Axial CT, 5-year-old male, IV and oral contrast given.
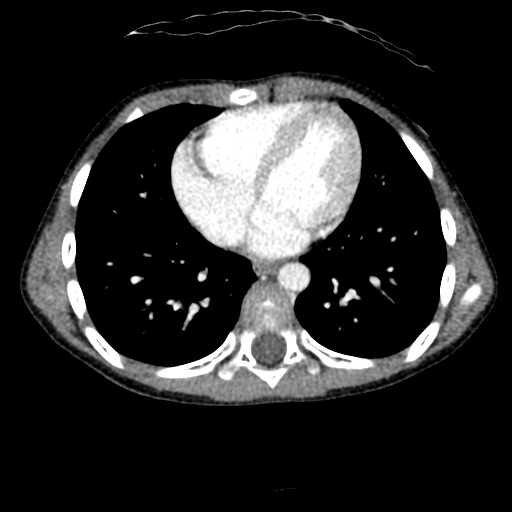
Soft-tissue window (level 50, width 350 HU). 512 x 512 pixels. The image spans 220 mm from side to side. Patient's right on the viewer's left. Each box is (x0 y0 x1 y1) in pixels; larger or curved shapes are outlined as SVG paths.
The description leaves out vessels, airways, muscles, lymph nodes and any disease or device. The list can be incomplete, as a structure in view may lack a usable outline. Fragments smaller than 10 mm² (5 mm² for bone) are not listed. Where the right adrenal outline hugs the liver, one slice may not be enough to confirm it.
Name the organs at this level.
Right lung, heart, spinal canal, esophagus and left lung.
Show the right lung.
Outline M177 105L205 106L216 112L193 126L175 146L169 163L173 198L188 225L208 243L248 262L253 279L241 297L233 325L213 350L182 362L158 363L119 351L99 330L80 283L76 229L86 183L111 139L126 125Z with a hole M205 267L208 277L199 283L196 274Z with a hole M178 296L187 302L205 296L211 300L206 309L188 321L182 312H174L167 304L169 299Z; 51.5 cm².
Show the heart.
Outline M308 100L336 104L351 120L357 133L359 177L340 221L303 252L279 259L256 257L243 249L226 248L207 239L185 215L174 193L171 170L179 144L195 128L227 110Z; 43.7 cm².
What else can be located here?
- Spinal canal: outline M264 335L275 336L281 339L284 343V353L280 358L275 361H262L254 353L253 348L255 342L258 338Z
- Esophagus: (260 262 277 272)
- Left lung: outline M344 102L356 104L378 117L403 143L429 185L443 240L444 264L430 318L409 343L383 355H357L330 348L310 333L296 312V302L313 278L312 268L305 258L346 219L362 179V141L356 122L343 107Z with a hole M371 273L380 278L379 289L367 281L366 277Z with a hole M333 276L342 287H354L360 299L346 309L336 306L326 309L322 303L330 296V279Z; 40.1 cm²
- Bones: (61 233 75 267); (67 280 85 317); (70 164 89 205); outline M89 327L95 330L117 353L122 366L121 367H118L109 362L93 346L86 335V328Z; (127 109 141 120); outline M230 333L233 334L235 338L232 350L218 361L211 370L206 373L179 378L163 377L158 375L157 373L161 370L188 364L208 356L224 343Z; (220 372 231 379); (230 90 254 103); outline M245 332L253 333L254 335L250 344V352L255 360V364L252 366L253 368L265 371H272L278 370L280 368H285L286 370L273 387H271L265 380L246 366H237L235 364H231V362L237 356L240 350L241 337Z; (282 331 303 364); outline M303 331H305L318 344L328 350L347 356L365 359L370 361L372 364L370 366L363 368H342L327 365L314 352L304 345L301 336Z; (403 135 432 177); outline M433 323L438 324V329L435 337L430 344L415 359L408 361L406 360L408 351L413 343L421 333Z; (440 265 455 305); (441 210 456 244); (464 285 479 301)
- Skin surface: outline M286 71H320L347 78L390 102L425 132L469 206L491 256L497 292L489 313L471 336L440 362L393 385L358 395L311 402L212 406L155 399L117 385L58 345L33 317L22 295L20 278L24 258L58 182L76 151L101 119L121 100L141 88L179 79H245Z